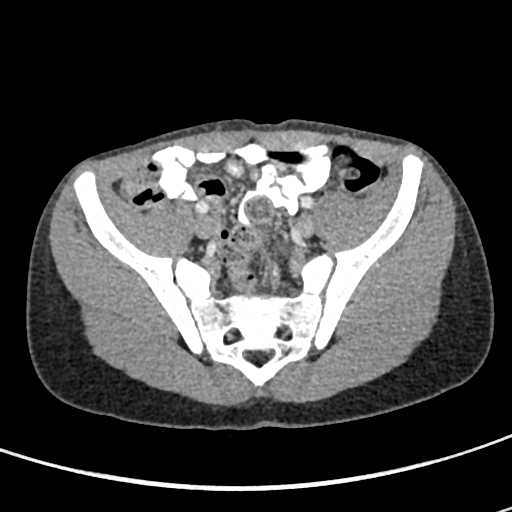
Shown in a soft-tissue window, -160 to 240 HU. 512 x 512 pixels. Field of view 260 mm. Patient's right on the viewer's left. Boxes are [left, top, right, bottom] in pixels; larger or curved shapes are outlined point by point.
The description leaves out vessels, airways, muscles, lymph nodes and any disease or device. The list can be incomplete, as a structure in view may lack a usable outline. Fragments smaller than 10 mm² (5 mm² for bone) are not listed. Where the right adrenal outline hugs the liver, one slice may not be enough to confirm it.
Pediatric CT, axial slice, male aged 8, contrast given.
Anatomy:
Large bowel: [120, 160, 166, 209]; outline 259,195 265,196 271,201 274,214 273,228 270,238 255,260 259,284 252,292 242,293 231,284 218,253 220,247 230,237 236,224 248,226 251,224 243,207 247,200; [329, 144, 381, 195]; area 17.5 cm². Small bowel at outline 250,143 286,150 303,150 324,144 330,155 327,180 319,190 299,195 298,210 293,215 284,207 275,207 268,195 253,195 242,204 242,211 249,222 241,223 238,221 240,202 248,190 256,188 256,184 247,177 229,175 223,168 222,159 208,164 194,163 185,175 187,183 193,184 199,175 206,174 225,183 228,197 221,206 221,217 229,235 221,242 208,202 204,199 194,202 171,199 160,183 163,165 152,155 172,145 202,153 217,153 237,150; area 21.4 cm². Bone at outline 409,155 418,158 422,166 414,208 404,230 361,277 326,344 318,348 314,334 303,357 287,362 260,385 231,364 215,360 203,340 199,353 191,350 144,278 104,247 94,235 74,187 84,172 93,174 100,203 116,229 140,251 154,257 171,258 172,281 188,309 192,307 192,301 178,284 175,273 181,259 209,274 209,297 222,301 234,296 248,299 296,298 304,291 301,273 304,266 318,256 326,255 332,265 318,294 321,318 326,291 337,265 335,254 359,246 383,223 398,196 402,163 with a hole 282,321 294,334 289,342 272,336 with a hole 232,326 241,331 244,339 225,346 222,336 with a hole 268,347 274,348 276,355 261,368 246,362 241,356 245,348. Body surface (skin) at outline 228,119 256,122 313,120 376,132 407,140 424,149 440,164 473,217 493,293 494,323 489,351 468,380 437,397 376,417 320,427 244,431 165,429 129,423 72,407 46,388 34,369 28,349 26,287 36,227 59,182 79,162 100,152 180,128.